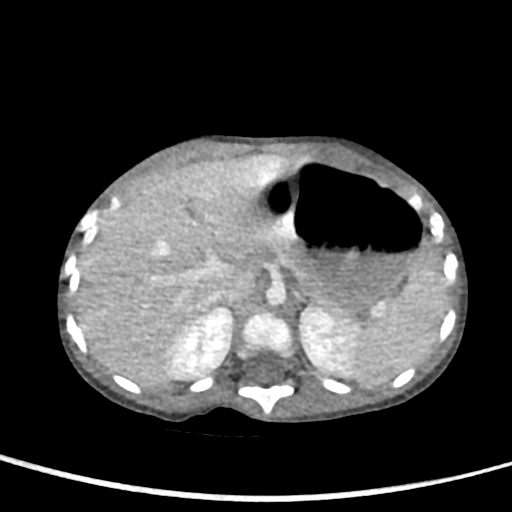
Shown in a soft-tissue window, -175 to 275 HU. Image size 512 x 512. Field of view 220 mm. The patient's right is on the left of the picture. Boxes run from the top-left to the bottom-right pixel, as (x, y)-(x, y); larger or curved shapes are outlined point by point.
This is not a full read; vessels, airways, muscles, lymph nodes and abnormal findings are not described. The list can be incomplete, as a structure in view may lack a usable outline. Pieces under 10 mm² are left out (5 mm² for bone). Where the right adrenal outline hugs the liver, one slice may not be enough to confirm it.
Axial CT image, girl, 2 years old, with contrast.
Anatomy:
Liver: outline (256, 154) (280, 156) (292, 164) (292, 169) (287, 175) (265, 185) (255, 200) (257, 211) (272, 220) (277, 231) (274, 242) (260, 261) (252, 291) (243, 296) (237, 289) (229, 288) (225, 293) (226, 304) (201, 311) (174, 333) (164, 355) (164, 368) (169, 378) (167, 384) (148, 387) (104, 365) (90, 349) (77, 317) (81, 291) (80, 258) (95, 243) (100, 227) (128, 200) (183, 166)
Right kidney: outline (217, 307) (227, 308) (233, 319) (231, 342) (222, 362) (214, 371) (203, 377) (190, 380) (172, 378) (168, 372) (167, 355) (174, 338) (194, 319)
Vertebral canal: (247, 352)-(285, 385)
Stomach: outline (312, 161) (339, 166) (382, 182) (401, 195) (421, 218) (423, 242) (412, 258) (401, 288) (393, 297) (382, 299) (359, 312) (323, 300) (306, 288) (290, 263) (275, 249) (278, 224) (259, 210) (258, 198) (270, 184) (287, 178) (296, 168)
Left adrenal: (292, 289)-(307, 309)
Left kidney: outline (312, 306) (347, 317) (357, 324) (357, 358) (351, 377) (343, 379) (329, 375) (316, 368) (308, 359) (301, 341) (300, 316) (307, 307)
Spleen: outline (426, 247) (433, 249) (439, 257) (448, 299) (437, 341) (422, 359) (387, 381) (362, 384) (355, 379) (361, 335) (382, 317) (401, 293) (415, 257)
Bone: (65, 256)-(79, 292); (67, 315)-(86, 352); (81, 211)-(98, 244); (114, 375)-(139, 393); (190, 377)-(212, 391); outline (282, 385) (290, 386) (293, 389) (292, 393) (277, 399) (269, 412) (267, 413) (255, 399) (243, 396) (239, 393) (239, 390) (242, 387) (247, 386) (257, 386) (260, 388) (268, 389) (273, 386); (244, 313)-(289, 349); (323, 378)-(349, 393); (393, 368)-(413, 387); (409, 194)-(421, 209); (430, 213)-(443, 241); (440, 310)-(455, 340); (444, 254)-(457, 283)
Body surface (skin): outline (200, 134) (345, 138) (384, 156) (435, 197) (450, 219) (461, 245) (468, 281) (468, 302) (457, 349) (429, 386) (397, 405) (327, 421) (267, 422) (226, 410) (183, 421) (167, 421) (118, 405) (80, 375) (65, 351) (56, 313) (58, 275) (70, 235) (95, 197) (138, 156) (164, 142)